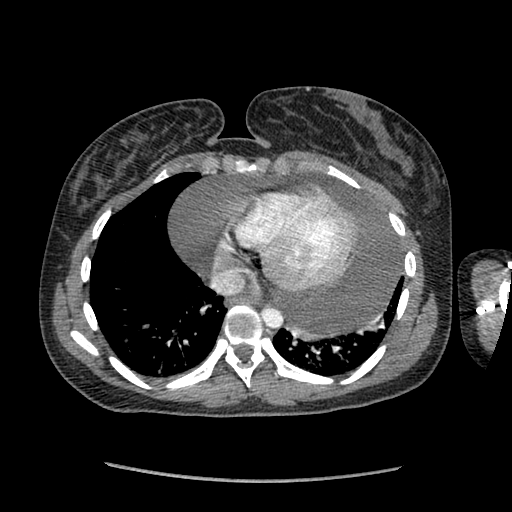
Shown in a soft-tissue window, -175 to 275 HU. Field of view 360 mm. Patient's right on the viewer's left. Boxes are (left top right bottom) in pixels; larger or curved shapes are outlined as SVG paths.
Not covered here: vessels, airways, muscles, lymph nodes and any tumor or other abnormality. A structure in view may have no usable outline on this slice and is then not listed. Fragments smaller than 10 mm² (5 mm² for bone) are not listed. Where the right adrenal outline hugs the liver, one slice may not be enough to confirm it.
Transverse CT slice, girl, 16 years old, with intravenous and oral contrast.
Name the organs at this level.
Spinal canal, right lung, left lung, heart, esophagus, right breast and left breast.
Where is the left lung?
Outline M282 328L295 339L304 341L332 338L352 332L362 334L366 331L383 330L385 334L375 350L358 366L345 373L328 376L291 363L276 350L272 342L273 337Z; outline M395 294L398 296L397 305L395 308L393 318L387 325L384 320V313L390 300Z.
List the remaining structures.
Spinal canal: outline M240 344L249 345L252 348V352L249 358L240 359L234 352V348Z
Right lung: outline M186 172H194L198 177L173 199L165 218V232L176 256L196 275L202 286L221 298L225 311L215 341L203 358L192 365L184 359L180 365L174 363L169 368L162 360L152 371L145 372L120 357L102 331L90 298L92 260L102 231L111 217L154 185Z with a hole M202 299L212 304L204 316L197 311Z with a hole M146 321L150 322V329L138 331L137 328Z with a hole M176 326L180 337L185 336L190 342L181 351L175 343L169 348L162 344Z
Heart: outline M296 182L315 184L338 194L350 206L359 225V247L348 272L332 285L316 291L283 292L254 282L235 267L224 243L226 222L242 199L267 186Z
Esophagus: (224 295 241 307)
Right breast: outline M193 98L211 100L221 109L224 124L217 137L199 149L168 160L143 181L106 199L79 234L68 236L61 233L55 224L58 200L70 170L86 148L107 128L131 114L159 104Z
Left breast: outline M304 86L334 88L366 96L411 123L430 145L445 173L447 194L441 206L431 211L413 209L394 192L341 159L319 152L278 150L256 139L246 122L251 101L266 90Z
Bones: outline M73 330L79 332L96 348L98 354L94 355L90 353L77 343L70 334Z; (80 257 90 281); outline M84 303H87L90 306L95 316L97 327L94 330L90 327L85 318L83 312Z; outline M108 210L110 214L107 220L97 237L92 238V230L94 225L98 219Z; outline M111 357L117 359L133 374L148 385L149 388H144L136 385L124 377L111 364Z; (154 170 167 181); outline M226 326L231 335L240 338L251 337L257 327L260 328L259 337L261 339L268 338L273 348L287 362L310 373L330 378L331 383L311 384L280 375L274 361L262 348L261 353L264 358L253 369L249 387L226 361L225 351L218 358L206 379L189 387L175 389L168 387L167 385L170 382L198 368L210 356L219 339L227 341L239 360L237 364L241 368H248L253 365L251 359L253 346L244 341L238 344L231 343L225 332Z; (227 305 248 316); (236 161 256 171); outline M329 166H332L353 179L359 187H354L342 179L329 174Z; outline M381 346L385 347L383 355L371 369L361 377L350 383H341L343 380L353 374Z; outline M390 213L397 216L404 225V235H400L394 229L389 218Z; outline M406 288L409 292L408 302L403 314L398 319V303L402 292Z; outline M408 252H411L413 254L416 261L415 273L412 276L408 275L405 272L404 267L405 256Z; (498 279 510 297)
Skin surface: outline M290 86H323L355 92L401 115L427 140L445 173L451 200L453 254L462 258L478 250L492 248L511 252L510 299L490 355L485 361H477L459 335L454 333L431 374L410 391L361 407L308 415L204 417L197 414L125 413L92 402L68 383L52 363L42 338L38 313L46 242L60 191L73 164L99 135L118 121L145 108L176 100H213L222 109L225 132L229 136H241L246 131V116L253 99L267 90Z